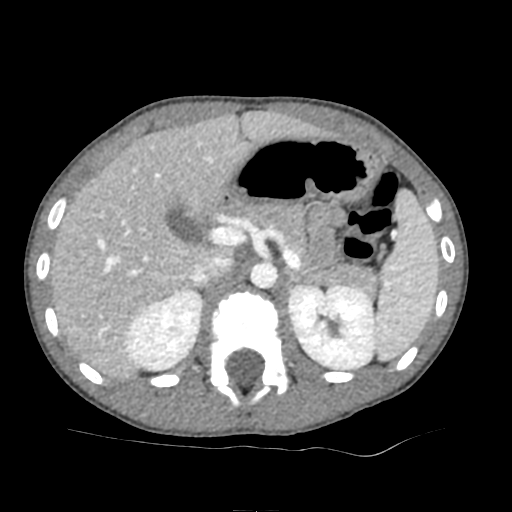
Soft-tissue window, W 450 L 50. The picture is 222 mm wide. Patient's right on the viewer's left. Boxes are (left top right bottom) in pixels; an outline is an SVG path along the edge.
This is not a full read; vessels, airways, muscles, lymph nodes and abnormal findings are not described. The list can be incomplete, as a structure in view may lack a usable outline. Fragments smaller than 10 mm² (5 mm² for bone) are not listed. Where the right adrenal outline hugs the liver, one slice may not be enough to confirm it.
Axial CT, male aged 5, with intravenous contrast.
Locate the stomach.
Outline M277 138H348L377 154L381 159V170L371 189L357 200L320 198L311 191L304 199L291 202L241 200L228 185L231 176L257 146Z.
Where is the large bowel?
Outline M386 166L391 167L399 175L391 212V226L380 238L376 256L369 262L360 264L340 253L335 233L346 220L345 208L351 203L364 199L370 193Z.
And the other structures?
Liver: outline M252 110L296 118L342 137L279 136L267 139L241 160L220 189L217 203L202 210L201 221L196 220L183 205L167 207L163 222L178 240L197 247L230 248L233 255H215L198 262L192 268L188 287L152 301L130 319L121 335L120 348L123 359L138 374L135 379L119 381L80 360L65 342L54 307L51 277L55 241L78 195L113 157L143 136Z
Right kidney: outline M181 290H194L202 299L201 320L193 346L180 362L167 369L152 372L135 367L127 360L123 351V338L128 326L143 309Z
Gallbladder: (165 206 205 244)
Duodenum: (204 209 213 221); (219 190 236 205)
Pancreas: outline M240 202L302 204L305 209L309 265L302 269L303 264L301 259L288 244L286 235L281 229L262 227L254 224L247 217L226 214L220 210L222 207L230 208Z; outline M338 265H359L372 269L375 272L377 279V292L375 297L372 299V297L364 289L348 282L338 281L323 285L318 283H307L303 280L307 274Z
Vertebral canal: (228 350 262 384)
Left kidney: outline M340 284L363 291L373 310V354L367 363L347 370L325 367L308 356L294 332L288 309L289 294L295 286L314 285L325 293L330 286Z
Small bowel: (307 203 345 269)
Spleen: outline M402 189L414 195L431 227L437 251L438 282L431 312L421 333L399 355L383 360L376 352V316L384 269L398 238L399 225L394 209Z
Bone: (36 253 50 279); (45 308 58 335); (47 199 65 228); (79 363 102 383); (151 374 179 387); outline M246 291L268 300L277 312L275 331L280 340L287 383L286 389L280 394L276 385H270L269 390L254 401L256 394L265 385L262 381L265 360L259 352L249 347L236 349L224 360L227 386L238 402L235 405L210 380L211 345L217 340L212 331V318L223 299L230 294Z; (324 371 352 382); (396 347 417 369); (426 199 441 221); (435 291 447 316); (440 237 455 262)
Body surface (skin): outline M192 95L305 97L355 108L395 133L443 184L457 209L465 235L468 258L465 296L443 348L408 388L344 419L304 433L186 438L143 431L113 417L79 395L51 365L34 332L24 290L26 245L43 197L70 161L118 121L148 104Z